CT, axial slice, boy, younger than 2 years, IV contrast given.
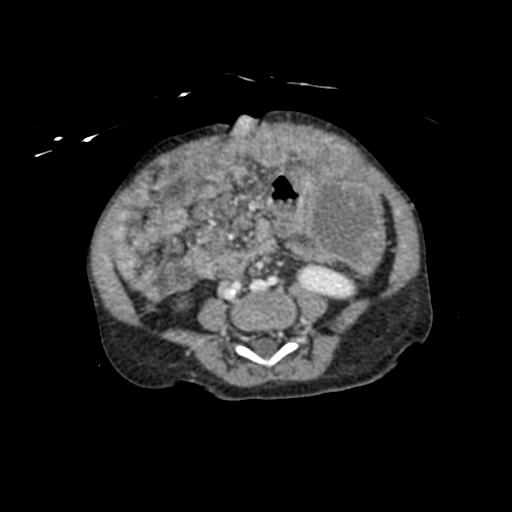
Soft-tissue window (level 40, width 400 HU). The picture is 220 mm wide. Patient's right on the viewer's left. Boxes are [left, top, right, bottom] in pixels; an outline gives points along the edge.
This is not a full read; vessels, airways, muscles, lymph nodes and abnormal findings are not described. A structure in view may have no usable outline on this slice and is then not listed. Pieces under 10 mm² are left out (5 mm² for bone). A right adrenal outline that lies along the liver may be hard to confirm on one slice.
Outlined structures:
| Structure | Location |
|---|---|
| Large bowel | outline 134,186 144,188 148,192 148,199 144,210 130,224 127,236 139,254 135,273 150,288 154,297 153,301 135,291 123,279 116,267 112,254 111,242 116,216 125,195; outline 287,238 301,238 312,241 326,253 333,257 336,260 336,263 330,266 319,261 304,261 284,248 283,242 |
| Small bowel | outline 260,131 287,132 323,142 362,172 380,192 344,169 323,167 317,173 309,210 308,229 312,239 276,237 275,251 252,258 243,279 198,279 191,289 169,294 155,304 153,290 138,275 141,255 129,237 130,226 146,210 150,198 149,190 139,181 190,148 with a hole 236,159 252,159 275,169 267,180 257,181 255,192 263,197 275,215 274,221 259,216 249,222 243,216 242,206 229,203 233,197 225,184 225,175 230,172 242,188 242,179 248,174 245,167 235,162 with a hole 212,207 219,207 226,214 226,221 221,227 205,223 194,232 195,244 179,259 165,260 156,265 147,262 144,255 153,243 208,219 208,211 with a hole 232,226 240,229 253,227 256,230 255,246 227,249 224,246 225,233 |
| Right kidney | [170, 294, 193, 311] |
| Left kidney | [296, 264, 357, 299] |
| Spleen | outline 327,168 345,171 367,184 381,204 385,251 376,272 368,279 362,278 346,263 326,251 312,235 310,217 319,173 |
| Bone | outline 301,335 305,337 305,342 301,343 299,346 288,352 272,364 259,363 238,353 236,350 238,346 243,346 261,359 268,361 292,338 |
| Body surface (skin) | outline 280,110 308,113 349,132 375,156 412,201 425,241 432,315 427,333 378,379 350,389 308,397 231,400 190,385 151,388 128,380 116,370 105,353 88,284 87,247 100,212 135,163 158,142 201,126 |